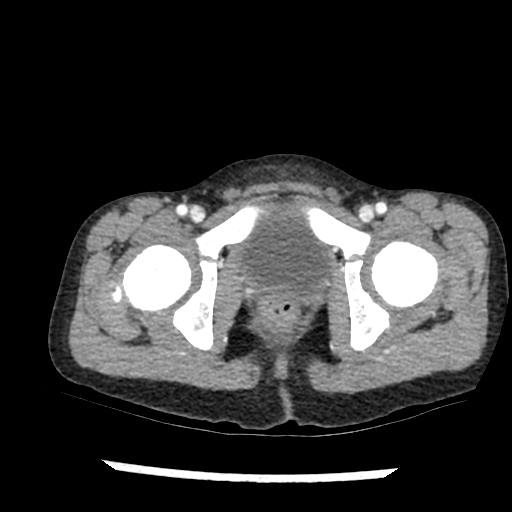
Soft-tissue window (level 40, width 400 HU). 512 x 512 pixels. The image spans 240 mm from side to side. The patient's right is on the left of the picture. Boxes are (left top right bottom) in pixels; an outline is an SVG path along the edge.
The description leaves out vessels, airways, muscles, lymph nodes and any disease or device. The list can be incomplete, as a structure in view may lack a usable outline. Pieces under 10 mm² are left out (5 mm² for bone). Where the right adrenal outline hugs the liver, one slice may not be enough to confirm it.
CT, axial slice, 6-year-old boy, contrast-enhanced.
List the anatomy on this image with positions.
Bladder: outline M276 202H296L304 206L314 234L332 250L335 260L333 275L323 291L313 295L256 291L249 288L240 276L237 248L254 228L262 205Z
Rectum: (255 295 301 344)
Upper right femur: outline M151 245L171 247L185 259L189 267L190 278L183 294L172 304L155 310L136 307L124 294L119 301H115L112 294L113 287L123 277L132 261Z
Upper left femur: outline M393 242H407L421 247L435 258L438 267L437 279L427 296L417 303L404 307L384 300L378 293L372 278V267L377 254Z
Remaining bones: outline M203 260L215 262L217 265V282L211 321L213 339L208 349H201L191 344L173 324L175 311L185 304L201 286L202 269L200 262Z; outline M245 207H253L258 210L249 233L237 243L224 244L220 248L215 259L208 255L202 254L196 241L197 238L224 222Z; outline M311 208H318L342 223L367 234L370 239L364 252L360 255L352 254L346 259L343 250L339 246L328 244L321 240L314 232L311 224L308 213Z; outline M357 260L362 261L359 272L362 289L389 316V325L370 345L362 350L354 349L350 344L351 319L344 271L342 269L347 262Z
Body surface (skin): outline M271 154L316 158L361 180L387 188L457 194L473 200L488 212L501 234L510 260V301L487 362L468 390L442 401L348 427L285 425L245 429L183 419L119 401L70 381L57 369L49 349L50 317L66 257L85 220L118 198L185 188L232 163Z